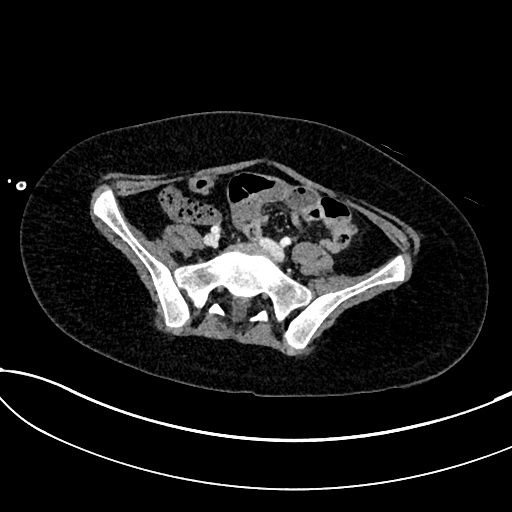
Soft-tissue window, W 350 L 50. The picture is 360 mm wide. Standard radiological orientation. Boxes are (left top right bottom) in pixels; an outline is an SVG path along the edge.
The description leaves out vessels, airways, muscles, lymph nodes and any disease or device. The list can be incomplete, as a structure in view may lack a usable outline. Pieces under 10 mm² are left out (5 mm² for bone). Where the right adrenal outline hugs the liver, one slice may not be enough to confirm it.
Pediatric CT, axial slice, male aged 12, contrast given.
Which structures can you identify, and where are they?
| Structure | Location |
|---|---|
| Small intestine | outline M244 170L277 176L292 186H307L344 203L351 210V221L358 232L351 237L344 250L331 253L318 242L321 238H332L322 220L309 221L301 232L292 221L290 209L276 201L261 206V213L269 216L268 222L261 226V235L256 240L248 239L234 227L227 198L229 179L236 172Z |
| Large intestine | (157 185 222 224); (188 175 216 195) |
| Bones | outline M107 191L111 193L130 234L172 276L180 268L184 270L203 264L228 252L263 256L285 276L304 287L310 294V302L371 278L398 257L403 261V278L371 285L338 303L302 347L291 345L286 332L305 307L299 305L279 319L273 300L263 291L254 295H235L224 285H217L199 306L183 286H178L188 317L174 327L166 322L146 264L132 246L94 212L96 201Z; (210 304 222 313); (253 312 266 319) |
| Skin surface | outline M228 110L310 120L347 132L392 155L443 193L460 210L481 247L488 290L479 333L453 366L423 383L378 393L259 397L192 387L143 373L84 347L54 324L34 296L20 250L22 215L36 182L70 148L97 134L173 116Z |